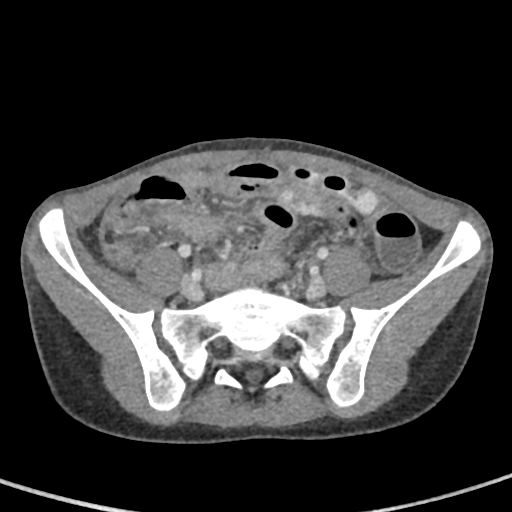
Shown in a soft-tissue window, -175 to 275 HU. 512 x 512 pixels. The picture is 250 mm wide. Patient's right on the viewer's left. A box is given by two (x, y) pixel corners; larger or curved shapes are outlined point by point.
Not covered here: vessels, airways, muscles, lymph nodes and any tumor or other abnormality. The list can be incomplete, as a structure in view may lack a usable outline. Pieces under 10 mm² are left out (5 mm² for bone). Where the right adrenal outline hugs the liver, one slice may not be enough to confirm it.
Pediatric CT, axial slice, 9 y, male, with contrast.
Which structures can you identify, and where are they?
[{"structure": "large intestine", "location": ["outline (157, 173) (173, 174) (184, 186) (187, 195) (182, 201) (153, 215) (145, 235) (146, 249) (140, 262) (131, 270) (119, 269) (106, 259) (100, 247) (99, 227) (104, 210) (125, 188) (143, 177)", "outline (305, 222) (311, 222) (314, 225) (313, 229) (294, 247) (285, 252) (282, 251) (281, 245) (284, 239)", "outline (385, 209) (402, 209) (406, 211) (413, 219) (419, 233) (421, 241) (419, 257) (412, 266) (405, 270) (396, 271) (386, 267) (381, 263) (377, 254) (370, 218) (376, 212)"]},
{"structure": "small intestine", "location": ["outline (258, 159) (340, 174) (385, 197) (393, 205) (373, 211) (367, 219) (367, 228) (359, 234) (349, 225) (316, 215) (303, 215) (279, 243) (279, 251) (288, 268) (281, 277) (212, 292) (204, 285) (202, 268) (207, 264) (225, 263) (241, 246) (256, 243) (266, 228) (255, 223) (242, 223) (228, 228) (212, 243) (197, 243) (156, 227) (152, 220) (158, 213) (181, 204) (189, 196) (181, 178) (184, 170) with a hole (206, 189) (231, 198) (269, 197) (276, 201) (262, 203) (251, 213) (201, 213) (195, 209)"]},
{"structure": "bones", "location": ["outline (53, 209) (62, 211) (73, 254) (94, 286) (112, 303) (128, 312) (143, 313) (153, 310) (151, 328) (156, 344) (185, 385) (179, 401) (171, 409) (159, 410) (150, 404) (143, 368) (129, 336) (99, 299) (62, 267) (45, 246) (39, 223)", "outline (247, 288) (291, 299) (310, 308) (338, 306) (343, 311) (343, 330) (334, 339) (327, 359) (315, 367) (318, 370) (316, 377) (311, 377) (300, 365) (303, 345) (297, 338) (282, 332) (269, 346) (259, 351) (242, 349) (226, 335) (217, 335) (204, 346) (207, 356) (201, 374) (194, 379) (184, 371) (184, 364) (163, 335) (162, 312) (165, 309) (192, 310)", "(215, 369)-(241, 387)", "(265, 366)-(292, 387)", "outline (461, 221) (467, 222) (475, 230) (480, 240) (479, 249) (467, 260) (431, 280) (398, 308) (377, 335) (365, 369) (364, 391) (361, 397) (350, 405) (339, 406) (332, 399) (327, 382) (340, 353) (352, 337) (356, 323) (351, 308) (379, 310) (407, 294) (434, 268)"]},
{"structure": "skin surface", "location": ["outline (255, 137) (291, 139) (345, 152) (460, 200) (481, 216) (491, 237) (491, 270) (475, 341) (456, 382) (434, 407) (412, 421) (375, 433) (334, 439) (156, 443) (103, 433) (74, 419) (52, 395) (32, 336) (20, 264) (22, 239) (30, 217) (44, 200) (57, 192) (105, 178) (170, 150) (207, 140)"]}]